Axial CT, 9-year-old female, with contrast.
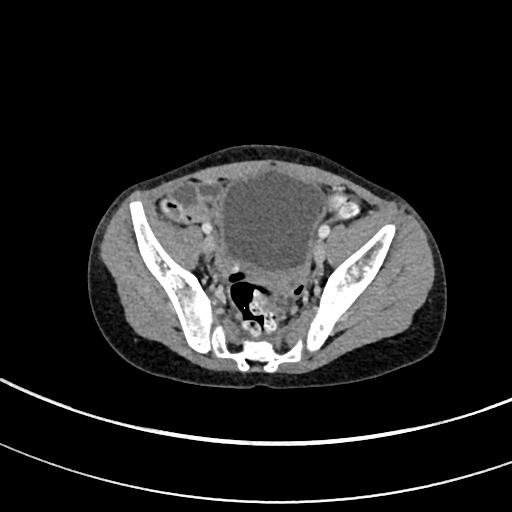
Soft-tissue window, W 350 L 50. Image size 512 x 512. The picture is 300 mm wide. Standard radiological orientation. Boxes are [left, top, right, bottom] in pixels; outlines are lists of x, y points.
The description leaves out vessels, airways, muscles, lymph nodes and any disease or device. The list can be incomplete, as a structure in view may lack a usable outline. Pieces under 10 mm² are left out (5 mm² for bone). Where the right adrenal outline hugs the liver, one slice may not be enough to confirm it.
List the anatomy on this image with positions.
| Organ or tissue | Where |
|---|---|
| Small bowel | [167, 181, 223, 210] |
| Large bowel | [158, 198, 211, 224]; [227, 262, 247, 281]; [328, 191, 361, 218] |
| Bladder | outline 272,168 317,184 327,201 325,213 315,229 307,261 298,271 283,275 248,268 228,256 222,247 220,207 226,187 232,180 |
| Rectum | outline 300,279 306,281 306,290 289,309 280,315 277,329 273,333 261,339 255,339 242,330 230,305 229,284 239,280 284,284 |
| Bone | outline 137,201 141,203 146,221 163,250 180,267 196,278 210,302 211,321 208,333 210,348 206,352 197,351 188,343 167,292 141,256 130,210 130,204; outline 218,327 221,328 224,336 225,349 230,354 238,354 243,352 246,342 266,342 270,344 271,349 275,354 282,356 290,351 300,341 301,348 299,359 296,361 283,361 279,363 273,371 267,371 264,369 264,367 268,364 265,359 246,357 244,361 248,368 246,370 242,370 238,367 238,363 233,358 220,357 216,354 212,345 212,337; outline 389,224 394,227 394,234 376,274 336,320 321,345 316,349 309,349 308,333 318,313 321,296 329,277 350,256 |
| Body surface (skin) | outline 246,144 282,145 315,152 397,194 417,212 439,248 447,287 443,331 429,355 381,377 347,385 289,390 217,389 149,375 128,363 110,346 94,319 87,287 90,245 107,209 121,193 139,182 212,152 |